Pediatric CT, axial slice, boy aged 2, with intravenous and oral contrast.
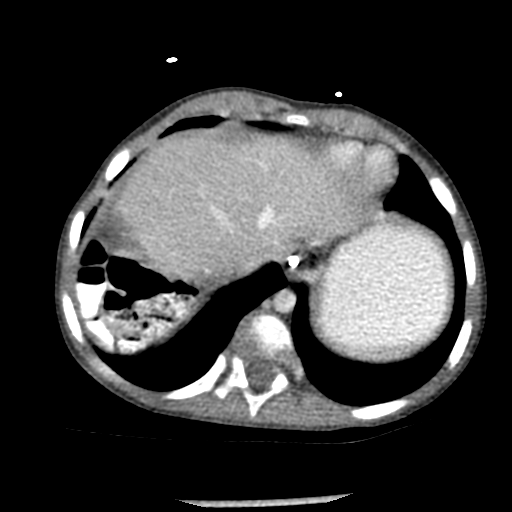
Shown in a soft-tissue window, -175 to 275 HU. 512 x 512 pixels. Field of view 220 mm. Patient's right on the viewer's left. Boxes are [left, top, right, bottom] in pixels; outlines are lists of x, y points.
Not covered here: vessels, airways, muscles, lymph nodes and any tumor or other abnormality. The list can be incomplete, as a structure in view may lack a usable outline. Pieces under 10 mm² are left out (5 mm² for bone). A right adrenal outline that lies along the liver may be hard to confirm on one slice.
On this slice:
[{"structure": "spinal canal", "location": ["[244, 356, 276, 389]"]},
{"structure": "right lung", "location": ["outline 112,258 131,260 138,266 158,274 173,287 169,291 158,291 147,297 134,299 118,309 110,309 105,306 108,293 113,292 122,298 128,294 124,289 117,287 110,280 108,265", "outline 273,264 281,269 285,284 239,319 225,346 209,368 196,379 173,389 149,389 127,379 106,361 106,356 115,356 133,362 160,349 222,290 257,276", "[180, 116, 217, 128]"]},
{"structure": "left lung", "location": ["outline 403,156 419,169 451,221 463,258 463,318 444,361 418,387 377,403 342,403 329,397 310,380 302,362 302,287 306,291 306,319 312,336 334,356 364,365 394,365 418,357 442,335 454,311 456,271 445,240 429,225 387,205 400,175"]},
{"structure": "heart", "location": ["outline 342,138 360,140 368,145 383,144 389,147 397,161 397,172 394,179 371,193 364,194 360,192 322,149 326,142"]},
{"structure": "esophagus", "location": ["[285, 253, 302, 271]"]},
{"structure": "liver", "location": ["outline 184,134 279,137 306,142 316,148 360,194 369,209 369,217 359,227 316,245 290,251 283,259 266,259 242,273 207,279 171,273 148,257 126,233 115,216 114,201 130,172 152,147 167,138"]},
{"structure": "spleen", "location": ["outline 335,347 342,350 358,353 385,352 412,347 416,347 417,350 411,355 400,359 382,362 369,362 345,357 339,354 334,349"]},
{"structure": "stomach", "location": ["outline 383,219 414,224 441,246 447,257 450,276 447,313 434,335 421,344 372,351 346,349 327,341 318,328 318,285 339,243 352,232"]},
{"structure": "large intestine", "location": ["outline 92,236 100,237 108,245 167,275 205,284 201,300 184,321 153,345 132,353 103,349 85,330 72,287 74,264 83,243"]},
{"structure": "skeleton", "location": ["[63, 294, 82, 341]", "[69, 211, 83, 249]", "[105, 150, 129, 180]", "outline 220,355 224,357 225,365 210,389 185,398 177,399 167,397 169,394 192,384 204,376 215,364", "[215, 357, 247, 397]", "outline 278,374 282,374 285,377 287,384 280,391 277,393 273,393 269,396 258,407 255,414 251,415 250,404 245,396 245,392 253,396 259,396 267,393 272,389 272,383", "[253, 316, 290, 352]", "[286, 115, 308, 124]", "outline 402,400 405,401 405,403 402,406 394,411 375,418 358,418 354,416 352,413 354,410 369,406", "[430, 178, 455, 214]", "[450, 320, 471, 366]", "[464, 241, 475, 285]"]},
{"structure": "outer skin contour", "location": ["outline 221,87 252,88 295,99 345,103 368,110 410,135 440,166 457,191 481,256 485,282 483,324 474,350 460,372 440,393 415,411 381,425 328,432 261,430 206,423 159,413 126,399 90,374 68,348 56,314 55,273 60,239 76,203 104,160 129,133 175,102"]}]